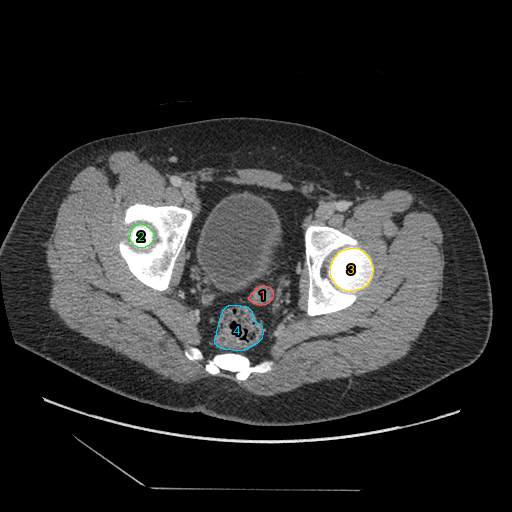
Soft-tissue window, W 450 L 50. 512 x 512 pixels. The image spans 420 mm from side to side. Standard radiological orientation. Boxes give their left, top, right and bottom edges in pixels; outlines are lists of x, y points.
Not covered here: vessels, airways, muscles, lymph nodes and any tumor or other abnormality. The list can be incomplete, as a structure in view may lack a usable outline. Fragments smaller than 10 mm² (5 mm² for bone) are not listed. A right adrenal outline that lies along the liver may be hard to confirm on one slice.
Pediatric CT, axial slice, 15-year-old boy, IV and oral contrast given.
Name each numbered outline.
1: large intestine
2: right femoral head
3: left femoral head
4: rectum
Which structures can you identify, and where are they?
The large intestine is at left=248, top=285, right=273, bottom=305; 2.6 cm². Urinary bladder: outline (241, 192) (262, 198) (275, 210) (279, 219) (279, 236) (266, 269) (244, 287) (224, 291) (212, 283) (200, 266) (197, 246) (202, 228) (217, 204); 41.4 cm². Rectum at left=214, top=305, right=263, bottom=350; 11.8 cm². Right femoral head at left=129, top=223, right=154, bottom=247; 3.3 cm². Left femoral head at left=330, top=248, right=373, bottom=291; 10.1 cm². Other bones at outline (135, 204) (153, 207) (176, 206) (191, 213) (183, 246) (173, 263) (168, 285) (163, 290) (154, 289) (139, 280) (130, 271) (119, 250) (122, 242) (136, 253) (147, 254) (162, 240) (157, 228) (151, 222) (140, 219) (125, 222) (128, 208); left=186, top=348, right=201, bottom=359; outline (222, 354) (237, 354) (243, 356) (248, 360) (249, 366) (251, 368) (264, 363) (268, 363) (270, 368) (263, 372) (253, 371) (244, 380) (239, 380) (236, 377) (238, 373) (237, 371) (224, 369) (219, 366) (219, 371) (217, 373) (210, 373) (206, 369) (206, 366) (210, 362) (212, 362) (216, 356); outline (310, 226) (333, 228) (356, 241) (353, 247) (344, 244) (330, 251) (322, 260) (319, 268) (319, 276) (323, 280) (326, 279) (336, 290) (351, 292) (356, 297) (350, 305) (334, 312) (316, 315) (310, 315) (307, 312) (310, 275) (306, 259) (305, 235). Skin surface: outline (217, 118) (263, 118) (310, 126) (381, 160) (423, 174) (448, 189) (463, 205) (474, 225) (489, 278) (491, 328) (480, 355) (466, 367) (390, 405) (332, 421) (278, 426) (245, 425) (134, 401) (21, 346) (12, 332) (2, 295) (0, 245) (27, 196) (48, 169) (67, 153) (95, 140).